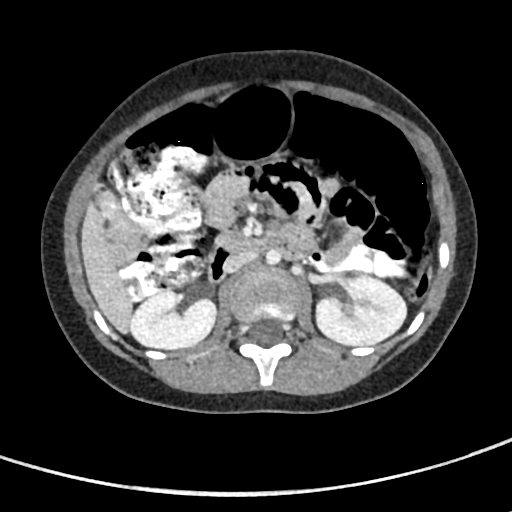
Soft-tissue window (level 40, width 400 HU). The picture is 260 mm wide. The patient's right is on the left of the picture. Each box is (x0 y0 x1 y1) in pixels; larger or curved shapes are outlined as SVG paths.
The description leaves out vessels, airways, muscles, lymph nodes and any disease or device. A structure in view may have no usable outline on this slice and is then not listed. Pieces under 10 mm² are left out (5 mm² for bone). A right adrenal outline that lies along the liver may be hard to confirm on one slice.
Axial CT, 5 y, female, with contrast.
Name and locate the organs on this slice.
[{"structure": "liver", "location": ["outline M91 202L94 203L99 213L109 255L130 304L127 333H120L106 316L95 299L86 276L82 255V226Z"]},
{"structure": "small intestine", "location": ["outline M99 181L105 183L117 199L122 213L148 241H155L168 233L195 234L200 232L199 239L194 243L162 250L140 248L131 259L118 265L110 251L101 212L92 197L94 186Z", "outline M280 156L293 159L317 176L342 180L358 189L387 220L402 245L405 276L386 279L360 270L340 273L318 271L306 259L288 254L290 239L272 228L271 206L262 200L245 202L226 227L217 228L206 222L204 193L218 173L230 167L265 163Z"]},
{"structure": "large intestine", "location": ["outline M197 99L207 100L213 106L211 141L215 159L198 182L203 221L194 231L167 230L149 239L123 211L120 195L106 181V166L133 130L184 102Z", "outline M186 246H196L203 251L205 257L203 274L190 284L158 289L133 303L117 269L134 260L136 254L141 250L161 253Z", "outline M297 89L318 92L376 111L397 123L417 148L427 170L433 203L432 271L427 294L418 304L413 305L405 296L414 278L407 264L409 250L372 199L345 179L316 173L288 152V143L296 126L293 93Z"]},
{"structure": "right kidney", "location": ["outline M163 291H173L179 295V300L171 310L176 313L184 311L196 301L204 298L213 302L216 308L215 321L209 333L200 342L180 349H152L133 337L130 328L135 311L145 300Z"]},
{"structure": "duodenum", "location": ["outline M264 236L286 238V249L274 247L262 252L253 250L235 251L227 258L223 264L225 272L224 278L219 283H212L208 279L209 259L212 249L215 245L218 244L229 247H250L253 245L256 239L262 238Z"]},
{"structure": "stomach", "location": ["outline M251 82L271 83L285 89L292 103L293 124L286 143L275 156L253 162H238L224 156L216 147L213 138L214 113L224 95Z"]},
{"structure": "pancreas", "location": ["(215 230 252 245)"]},
{"structure": "spinal canal", "location": ["(247 318 284 348)"]},
{"structure": "left kidney", "location": ["outline M353 275L369 276L386 283L403 298L407 306L401 326L391 335L368 345L352 346L336 342L325 335L316 324V303L325 297L336 298L348 315L352 313L353 301L346 284Z"]},
{"structure": "bones", "location": ["(96 315 106 330)", "(150 352 161 358)", "outline M246 344H254L262 348H270L279 344H285L289 347V352L278 360L271 381L268 384L265 385L261 382L260 373L255 362L250 357L242 353L241 348Z", "(266 305 278 315)", "(354 348 370 355)", "(410 315 422 331)", "(440 246 449 264)"]},
{"structure": "skin surface", "location": ["outline M270 49L310 50L353 62L403 93L431 121L463 173L475 210L477 255L469 295L453 328L426 367L396 391L361 405L323 413L218 414L173 409L134 399L105 383L85 365L54 316L41 264V229L46 204L57 180L86 140L120 102L147 80L192 58L220 52Z"]}]